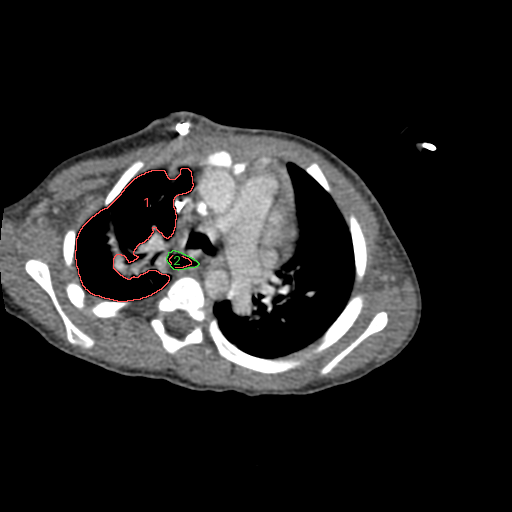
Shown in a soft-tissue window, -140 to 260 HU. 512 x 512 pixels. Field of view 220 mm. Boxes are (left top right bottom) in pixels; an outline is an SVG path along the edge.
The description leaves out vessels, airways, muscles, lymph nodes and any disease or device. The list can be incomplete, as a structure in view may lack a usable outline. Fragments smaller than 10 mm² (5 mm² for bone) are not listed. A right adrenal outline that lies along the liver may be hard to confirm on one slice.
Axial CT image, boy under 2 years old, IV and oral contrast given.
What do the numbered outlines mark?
1: right lung
2: esophagus
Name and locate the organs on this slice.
The spinal canal is at (166 310 192 335). Right lung at outline M181 168L191 171L193 186L173 200L176 219L171 236L166 238L153 227L148 239L134 250L138 256L136 259L128 262L120 254L113 259V267L128 279L156 270L168 275V282L151 295L127 301L90 293L82 285L75 259L76 238L82 226L106 208L137 176L151 170H164L170 179H174Z; (169 255 191 267). Left lung: outline M290 164L307 173L339 210L351 238L354 277L342 310L317 338L285 355L259 357L242 350L225 336L214 307L226 300L238 317L251 321L259 318L260 305L270 310L275 304H283L291 298L293 283H287L278 274L294 254L300 236L294 187L288 172Z. Esophagus: (166 250 199 270). The bones are at outline M30 260L40 261L47 266L51 287L60 309L70 322L93 342L91 345H77L72 343L68 339L66 325L51 296L26 270V264Z; (63 231 74 264); (67 284 83 307); (93 302 123 317); outline M138 162L142 164L140 168L128 180L120 191L108 203H106V198L121 177L127 170Z; outline M153 320H159L163 326L164 333L167 336L180 342H183L186 337L197 328L201 332V340L196 343H189L183 345L175 351L170 352L164 347L161 338L155 331L152 325Z; outline M182 278L193 279L198 283L201 289L203 295V305L199 309L203 312L204 316L201 320L195 319L190 315L187 310L182 308L177 307L171 311H164L159 308V303L168 296V292L171 287Z; (209 152 230 166); outline M213 321L215 322L217 329L222 336L240 351L250 356L273 362L297 363L282 371L266 373L245 367L231 361L220 353L212 337L210 332V324Z; (307 164 329 189); outline M356 297H359L361 299V308L352 324L336 341L327 347L318 350V348L324 342L325 336L329 329L348 304Z; outline M380 312H384L386 314L387 321L385 325L379 331L370 334L360 341L329 371L323 373L322 370L336 356L350 346L367 329L375 316Z; outline M352 217L355 219L361 230L366 247V264L364 272L361 276L358 274L355 261L350 223V219Z. The skin surface is at outline M173 112H191L224 126L283 132L303 138L330 152L361 179L402 246L419 289L417 326L397 354L355 379L310 393L268 391L249 395L231 388L191 389L159 377L120 373L68 353L8 310L0 270V241L6 210L67 160L134 134Z.